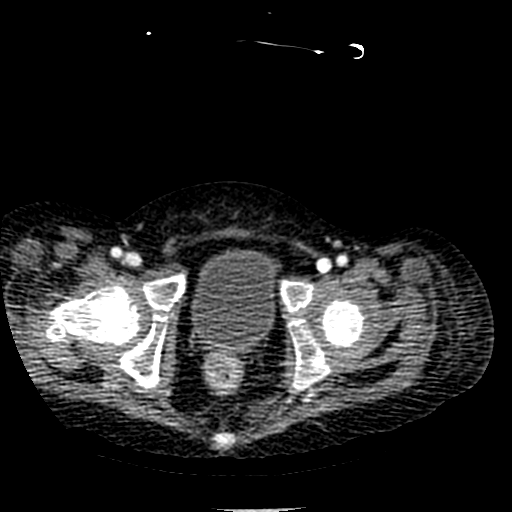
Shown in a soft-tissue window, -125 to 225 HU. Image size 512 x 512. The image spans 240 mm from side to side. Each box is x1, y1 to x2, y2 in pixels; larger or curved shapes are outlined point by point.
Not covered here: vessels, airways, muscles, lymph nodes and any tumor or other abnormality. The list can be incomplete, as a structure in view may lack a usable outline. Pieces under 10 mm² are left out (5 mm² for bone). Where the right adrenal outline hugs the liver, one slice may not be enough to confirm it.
Axial CT, boy, 4 years old, IV contrast given.
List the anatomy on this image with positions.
Right femoral head at outline [109, 286, 122, 288, 132, 301, 137, 330, 128, 341, 111, 344, 73, 336, 65, 336, 57, 341, 49, 338, 47, 331, 55, 308]. Urinary bladder: outline [234, 250, 260, 252, 274, 262, 274, 315, 268, 333, 258, 343, 241, 351, 223, 351, 207, 346, 198, 337, 192, 323, 191, 308, 202, 267, 214, 256]. Rectum at x1=201 y1=353 x2=244 y2=396. Left femoral head at x1=322 y1=302 x2=362 y2=346. Other bones at outline [154, 316, 165, 318, 168, 328, 163, 337, 159, 353, 157, 372, 159, 379, 154, 386, 145, 387, 139, 384, 133, 376, 120, 366, 120, 359, 126, 352, 133, 349, 148, 335, 145, 327]; x1=143 y1=275 x2=184 y2=310; x1=216 y1=435 x2=229 y2=443; x1=281 y1=281 x2=313 y2=311; x1=289 y1=320 x2=329 y2=389. The outer skin contour is at outline [216, 181, 250, 182, 273, 188, 349, 230, 380, 233, 418, 227, 450, 241, 475, 269, 492, 311, 492, 348, 477, 380, 427, 415, 395, 429, 324, 449, 273, 457, 198, 459, 145, 453, 116, 445, 64, 422, 33, 381, 1, 303, 1, 218, 20, 206, 38, 201, 67, 202, 122, 216, 174, 190].